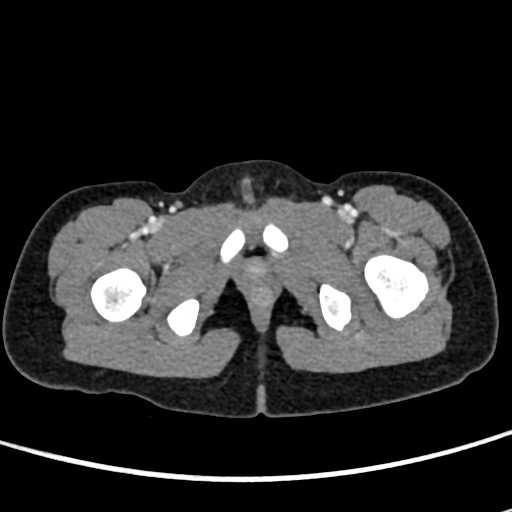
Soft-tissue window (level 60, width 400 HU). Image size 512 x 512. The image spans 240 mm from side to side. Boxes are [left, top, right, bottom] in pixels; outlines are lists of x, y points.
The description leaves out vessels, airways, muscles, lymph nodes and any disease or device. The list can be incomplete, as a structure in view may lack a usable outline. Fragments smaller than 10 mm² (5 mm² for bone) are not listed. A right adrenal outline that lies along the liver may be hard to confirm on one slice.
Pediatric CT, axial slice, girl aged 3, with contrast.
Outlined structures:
Right proximal femur: [90, 267, 146, 322]. Rectum at [251, 287, 273, 307]. Left proximal femur at outline 376,254 390,254 411,262 427,275 429,291 420,305 406,317 389,318 376,295 366,284 363,272 364,264 367,259. The other bones are at [167, 299, 199, 336]; [221, 229, 244, 262]; [263, 224, 287, 251]; [319, 284, 351, 330]. The outer skin contour is at outline 255,159 280,162 318,180 356,171 397,171 429,180 444,190 473,226 493,277 498,305 498,334 487,362 453,389 402,405 333,417 246,421 169,411 125,395 90,395 51,389 28,379 12,364 1,349 1,301 26,239 42,214 58,198 83,186 116,181 145,181 176,189 217,166.